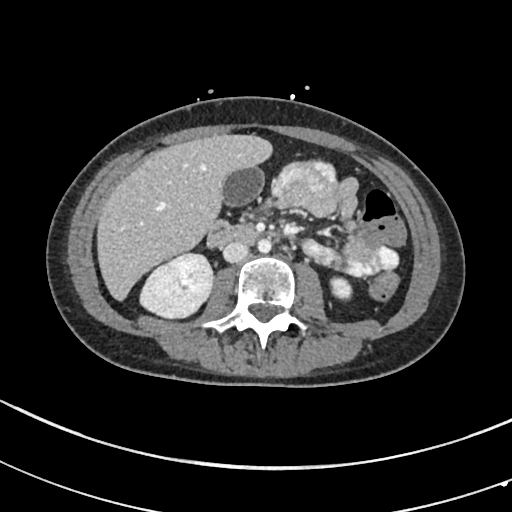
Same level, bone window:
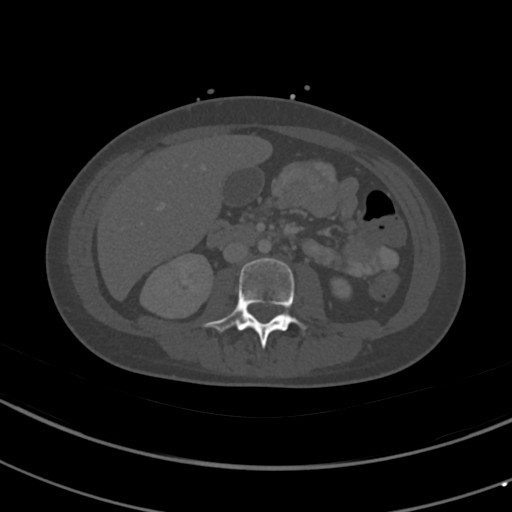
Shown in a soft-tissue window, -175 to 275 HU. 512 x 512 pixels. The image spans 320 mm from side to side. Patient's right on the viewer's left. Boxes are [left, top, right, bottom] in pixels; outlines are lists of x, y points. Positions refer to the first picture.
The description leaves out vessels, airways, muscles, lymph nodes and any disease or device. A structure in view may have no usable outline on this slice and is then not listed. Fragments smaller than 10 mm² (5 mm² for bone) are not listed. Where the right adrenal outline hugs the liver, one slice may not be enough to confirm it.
Pediatric CT, axial slice, female aged 16, contrast given.
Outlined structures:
| Structure | Location |
|---|---|
| Liver | outline 218,135 263,138 271,144 271,153 257,164 244,164 228,170 219,184 219,210 201,239 192,247 148,268 122,300 115,299 102,276 97,251 98,218 106,199 127,175 160,150 |
| Right kidney | outline 190,252 203,255 212,270 212,286 206,300 193,313 180,318 162,317 144,307 139,296 146,279 153,270 181,254 |
| Duodenum | [207, 219, 261, 248] |
| Gallbladder | [221, 166, 264, 206] |
| Small intestine | outline 310,158 329,161 339,182 348,176 357,179 358,204 352,219 357,224 358,235 370,248 385,245 396,251 399,255 396,268 368,276 354,276 308,257 301,250 301,241 305,237 337,251 348,241 349,233 335,211 315,217 307,209 293,206 263,215 253,213 252,209 270,193 272,183 284,165 |
| Left kidney | [330, 276, 352, 301] |
| Large intestine | [359, 187, 406, 246]; [368, 271, 400, 303] |
| Bones | outline 266,257 285,263 291,270 294,284 293,302 288,308 268,302 251,303 247,310 262,323 268,322 287,310 305,328 291,322 284,331 274,330 268,334 263,348 257,332 251,327 239,330 234,324 222,331 211,326 205,327 203,324 206,322 224,318 236,307 242,268 253,260 |
| Skin surface | outline 224,96 294,100 348,118 390,142 437,189 449,207 461,237 465,281 451,324 422,357 388,375 342,385 207,385 119,367 97,355 74,334 56,306 46,271 48,231 64,193 80,171 123,132 169,110 |